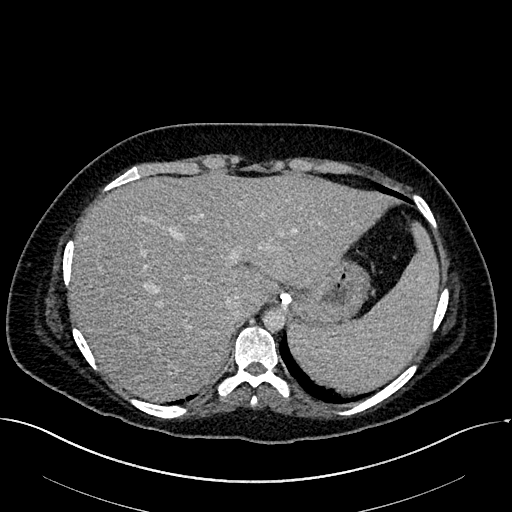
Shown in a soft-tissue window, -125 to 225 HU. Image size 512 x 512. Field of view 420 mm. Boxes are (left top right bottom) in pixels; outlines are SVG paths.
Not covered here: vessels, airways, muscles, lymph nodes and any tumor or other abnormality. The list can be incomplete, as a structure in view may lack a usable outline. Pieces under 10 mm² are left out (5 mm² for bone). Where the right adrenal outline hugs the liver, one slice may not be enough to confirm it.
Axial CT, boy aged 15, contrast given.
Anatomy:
Liver: outline M209 174L238 178L293 176L377 192L399 201L388 205L329 270L310 285L293 287L278 281L279 290L250 316L245 315L244 306L239 301L227 299L224 305L231 314L233 326L218 371L200 388L180 399H145L122 388L103 373L74 320L70 286L75 235L85 213L118 188L151 177L189 179Z
Vertebral canal: (244 363 265 375)
Stomach: outline M341 259L358 264L371 277L369 295L355 316L342 321H308L285 313L281 309L279 294L283 285L295 289L307 288L318 282Z
Left lung: outline M283 341L287 346L291 358L299 370L307 377L313 385L329 392L337 398V401H325L323 399L316 397L307 391L300 384L297 378L288 369L280 353V345Z; (380 188 389 192)
Spleen: outline M412 219L417 220L427 233L438 264L437 301L425 341L397 375L369 391L354 394L317 383L303 370L290 350L288 320L295 317L302 322L336 323L365 315L400 280L417 251L411 232Z
Bone: (63 242 73 284); outline M74 329L81 334L87 344L94 359L95 368L89 363L76 343L73 335Z; outline M133 168L137 170L136 172L138 177L121 183L119 185H115L108 189L105 188L117 178Z; outline M133 400L159 406H176L182 408L185 411L180 415L174 417H160L140 409L132 402Z; outline M255 326L266 331L273 340L277 361L271 371L276 377L285 382L288 392L286 397L268 381H262L256 386H253L244 380L225 395H221L218 390L221 384L235 376L238 372L239 366L235 358L236 340L246 328Z with a hole M253 360L260 361L268 370L258 376H253L245 372L243 368Z; (251 396 256 403); outline M413 366L415 367V370L409 379L387 397L360 411L350 414L341 413L351 410L368 400Z; outline M415 196L422 199L427 205L435 221L434 226L418 207L414 198Z; outline M444 290L447 291V305L439 324L434 329V317L438 306V302L440 300V296Z
Body surface (skin): outline M193 122H293L351 128L393 143L426 166L461 211L489 273L497 332L493 350L481 370L442 399L396 421L338 437L276 445L243 439H186L141 429L101 415L23 371L8 346L6 307L22 251L48 207L87 164L119 142L154 128Z